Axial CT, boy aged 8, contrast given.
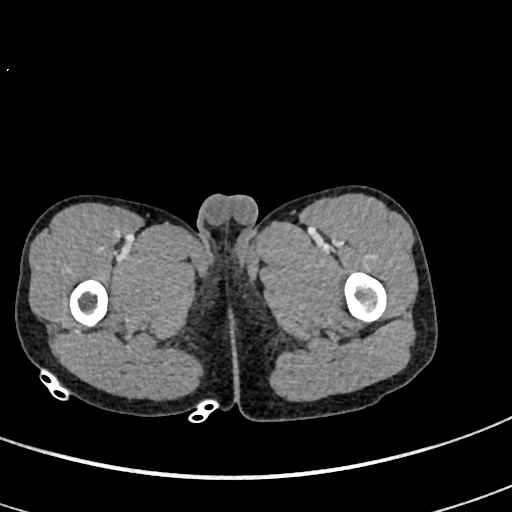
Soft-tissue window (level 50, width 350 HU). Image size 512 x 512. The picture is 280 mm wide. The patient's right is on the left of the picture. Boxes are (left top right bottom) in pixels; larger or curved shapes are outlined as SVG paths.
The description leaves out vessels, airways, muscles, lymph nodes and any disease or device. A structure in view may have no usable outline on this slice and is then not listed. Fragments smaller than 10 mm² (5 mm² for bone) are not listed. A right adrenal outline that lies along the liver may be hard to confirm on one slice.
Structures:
Gonads (testes): outline M214 194H222L227 198V212L223 222L220 225H213L208 222L201 212V206L203 202Z; outline M240 195L249 196L257 206L256 217L250 224L240 223L233 216L234 203L238 196Z. The skeleton is at outline M87 280H94L98 282L103 287L107 295V306L105 313L92 325H87L77 320L70 309V297L73 291L81 283Z; outline M356 272L363 273L375 279L380 283L385 292V308L377 318L370 321H365L353 315L346 301L344 292L346 281Z. Outer skin contour at outline M338 186L374 188L391 197L409 215L421 239L435 300L437 341L431 359L414 379L374 405L333 417L279 423L254 421L236 405L227 408L219 401L204 398L188 409L165 417L122 415L84 403L48 371L37 366L22 348L14 317L20 258L30 229L53 204L72 196L97 194L148 204L181 218H190L198 211L203 199L214 192L250 195L259 207L270 210L295 198Z.